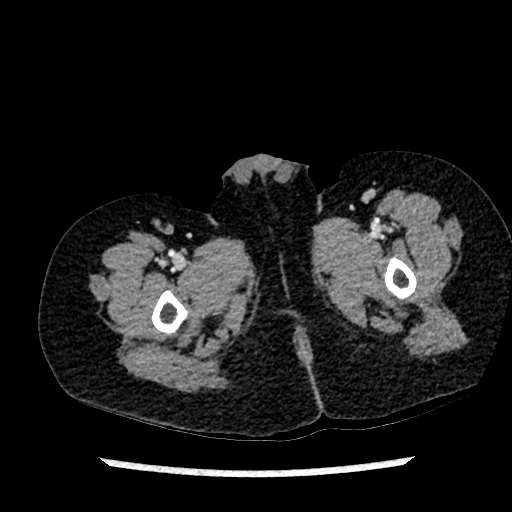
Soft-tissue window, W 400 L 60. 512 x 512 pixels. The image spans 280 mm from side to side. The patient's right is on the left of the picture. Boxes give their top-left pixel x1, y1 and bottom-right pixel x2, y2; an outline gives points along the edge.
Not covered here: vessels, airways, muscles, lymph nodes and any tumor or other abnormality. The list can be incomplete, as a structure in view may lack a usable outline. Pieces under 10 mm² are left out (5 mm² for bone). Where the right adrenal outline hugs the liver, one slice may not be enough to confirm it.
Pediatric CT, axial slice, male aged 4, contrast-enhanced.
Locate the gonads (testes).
At x1=234 y1=159 x2=252 y2=184; x1=273 y1=162 x2=294 y2=183; 2.0 cm².
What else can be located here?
- Bones: x1=151 y1=290 x2=187 y2=333; x1=384 y1=257 x2=416 y2=298
- Skin surface: outline [386, 150, 422, 153, 458, 167, 484, 190, 510, 227, 510, 299, 487, 363, 478, 379, 468, 388, 387, 417, 364, 421, 321, 420, 277, 435, 250, 437, 188, 433, 159, 427, 81, 403, 60, 386, 40, 342, 40, 295, 57, 244, 85, 214, 113, 200, 144, 193, 164, 194, 192, 208, 203, 208, 215, 196, 229, 168, 250, 156, 268, 155, 296, 162, 317, 183, 327, 184, 352, 158]